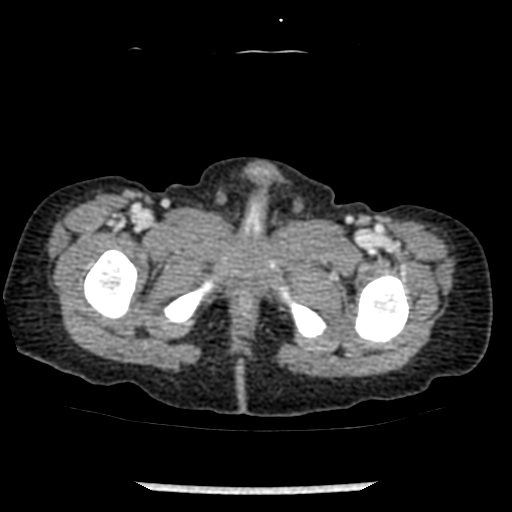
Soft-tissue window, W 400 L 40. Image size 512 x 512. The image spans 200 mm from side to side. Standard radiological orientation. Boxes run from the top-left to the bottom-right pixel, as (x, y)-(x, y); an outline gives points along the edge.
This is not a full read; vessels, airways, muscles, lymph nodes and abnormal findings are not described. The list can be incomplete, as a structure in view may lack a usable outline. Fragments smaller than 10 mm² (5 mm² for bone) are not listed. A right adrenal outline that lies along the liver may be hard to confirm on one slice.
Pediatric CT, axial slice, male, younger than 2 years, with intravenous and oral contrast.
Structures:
Rectum: (233, 291)-(253, 316)
Right proximal femur: outline (109, 250) (116, 250) (125, 256) (134, 267) (136, 274) (129, 305) (122, 315) (115, 318) (105, 315) (94, 307) (87, 299) (85, 292) (85, 281) (88, 274) (101, 256)
Left proximal femur: outline (382, 277) (396, 278) (401, 283) (407, 303) (407, 316) (402, 328) (386, 341) (363, 337) (355, 326) (363, 290) (370, 282)
Other bones: outline (207, 282) (210, 283) (210, 287) (203, 293) (191, 315) (185, 321) (171, 321) (166, 316) (164, 310) (172, 302) (185, 294) (200, 289); outline (293, 302) (305, 306) (322, 320) (325, 327) (320, 334) (314, 337) (307, 337) (299, 331) (292, 312) (291, 304)
Skin surface: outline (237, 157) (262, 157) (282, 162) (353, 202) (376, 207) (421, 206) (447, 214) (466, 226) (483, 248) (492, 287) (491, 331) (478, 362) (463, 373) (442, 379) (407, 397) (302, 417) (272, 419) (179, 409) (130, 386) (97, 384) (80, 379) (24, 352) (1, 305) (1, 301) (5, 301) (1, 280) (26, 222) (45, 198) (65, 186) (107, 176) (122, 177) (149, 186) (178, 184) (195, 178) (218, 162)